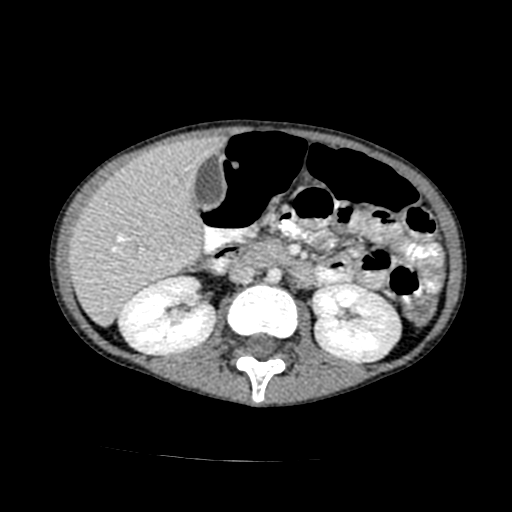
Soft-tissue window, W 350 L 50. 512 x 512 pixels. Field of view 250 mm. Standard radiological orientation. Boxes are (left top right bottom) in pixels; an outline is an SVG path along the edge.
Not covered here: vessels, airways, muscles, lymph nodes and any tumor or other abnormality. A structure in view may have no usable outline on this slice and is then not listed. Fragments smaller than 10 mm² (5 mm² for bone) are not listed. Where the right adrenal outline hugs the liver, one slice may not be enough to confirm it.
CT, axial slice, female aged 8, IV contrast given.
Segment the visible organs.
Spinal canal: (247 333 277 358). Liver: outline M220 135L225 139L199 161L191 180L193 205L201 226L197 259L137 287L109 322H95L80 303L69 264L70 242L85 204L110 177L140 154L174 142Z; about 38.9 cm² on this slice. Gallbladder: (194 150 223 207); about 3.1 cm² on this slice. The pancreas is at (253 239 287 252). The duodenum is at outline M229 244L254 250H272L299 260L307 261L311 263L314 268L315 285L311 288L301 287L292 281L282 267L274 265L259 267L244 262L232 266L223 274L218 275L213 273L208 265L211 254L216 249Z; about 5.3 cm² on this slice. Small intestine: outline M309 184L326 190L336 204L378 209L395 216L420 206L432 212L446 256V276L441 291L438 294L425 291L399 302L352 281L318 283L319 251L270 229L293 193Z; about 29.8 cm² on this slice. The large intestine is at outline M250 129L286 130L365 151L404 173L420 190L422 201L399 213L338 202L326 187L303 171L265 213L247 243H222L213 248L203 261L202 214L218 207L227 192L222 155L224 146L232 134Z; (400 294 437 331); about 33.6 cm² on this slice. Right kidney: outline M173 276H191L199 281L198 297L215 310L213 329L202 342L179 353L153 355L140 351L122 335L118 315L126 301L138 290Z; about 14.0 cm² on this slice. Left kidney: outline M333 283H348L365 288L388 302L399 316V339L379 359L368 362L345 359L327 351L317 341L314 333L317 316L312 298L320 287Z; about 13.2 cm² on this slice. Skeleton: outline M258 285L285 292L293 301L296 309V325L289 335L279 337L266 331L247 335L241 334L234 330L228 322L230 307L237 296L246 289Z; outline M244 356L252 357L258 362H266L268 360L277 358L284 363V368L280 372L274 373L268 380L264 390L263 399L260 401H255L252 397L253 387L249 375L244 370L239 369L236 364L238 359Z. The outer skin contour is at outline M215 120L334 130L406 161L440 190L461 227L466 275L457 313L445 334L427 354L397 373L342 395L301 405L254 407L199 395L134 371L102 356L80 338L58 305L50 277L52 231L64 202L93 169L119 151L174 128Z.